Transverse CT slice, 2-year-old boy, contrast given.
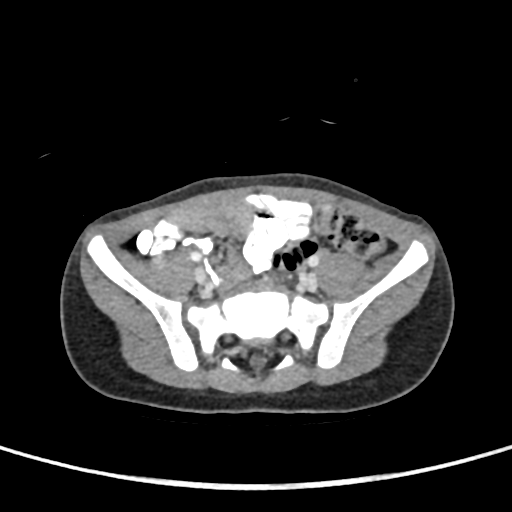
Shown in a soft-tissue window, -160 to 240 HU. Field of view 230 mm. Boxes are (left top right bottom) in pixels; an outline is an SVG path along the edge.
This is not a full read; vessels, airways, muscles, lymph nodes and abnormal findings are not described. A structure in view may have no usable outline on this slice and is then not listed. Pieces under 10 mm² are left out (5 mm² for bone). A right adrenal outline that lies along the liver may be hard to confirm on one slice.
Outlined structures:
Large intestine: (136 229 160 255); outline M307 238L315 239L319 244V248L314 255L306 260L304 267L296 271H285L277 269L273 266L272 257L279 248L288 243Z; outline M324 203L334 204L356 212L368 225L383 235L385 250L372 258L362 259L345 250L334 248L314 229V208Z
Small intestine: outline M257 192L307 201L312 207V233L277 247L270 257L271 268L261 275L219 293L205 270L203 255L196 247L180 245L163 251L154 242L156 236L152 225L171 210Z
Skeleton: outline M98 235L102 237L107 248L121 266L143 286L163 298L178 301L181 304V324L190 339L197 361V366L194 369L187 371L175 363L168 341L152 312L138 298L108 277L94 261L87 249L91 240Z; outline M263 292L280 294L288 301L290 310L297 297L325 305L327 319L315 328L311 345L306 349L302 347L296 334L286 326L269 338L244 339L234 332H223L216 338L212 351L205 352L199 329L188 320L189 309L193 306L208 308L215 304L224 318L222 304L226 299Z; (222 358 236 370); (276 355 292 369); outline M415 240L424 247L427 261L378 294L355 320L339 361L329 368L321 367L318 364V353L322 340L331 325L334 304L350 302L380 282L397 265Z
Outer skin contour: outline M272 172L305 173L339 182L417 216L433 230L451 275L453 319L445 346L423 381L405 395L367 409L299 415L181 413L113 399L89 386L68 357L60 323L64 271L70 253L86 227L109 212L192 182Z